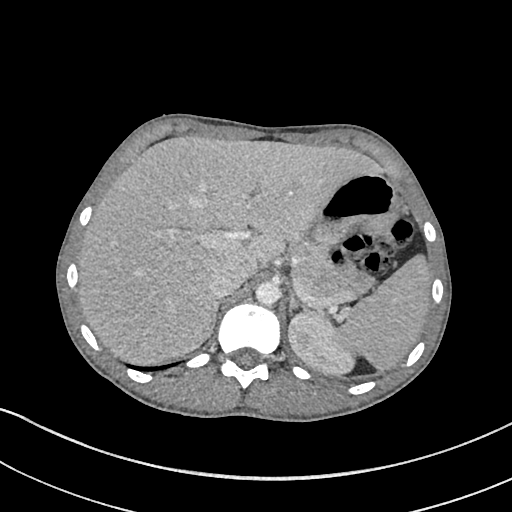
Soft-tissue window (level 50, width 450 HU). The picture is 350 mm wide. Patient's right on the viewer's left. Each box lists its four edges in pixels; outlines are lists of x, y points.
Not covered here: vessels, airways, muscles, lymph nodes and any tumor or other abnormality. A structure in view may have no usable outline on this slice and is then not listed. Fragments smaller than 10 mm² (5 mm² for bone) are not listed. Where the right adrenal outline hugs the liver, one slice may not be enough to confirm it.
Axial CT image, 16 y, male, contrast given.
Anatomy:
- Spinal canal: outline (244, 346) (256, 349) (260, 355) (259, 363) (254, 367) (248, 369) (242, 368) (233, 360) (234, 351)
- Liver: outline (179, 136) (346, 148) (371, 158) (383, 168) (383, 172) (357, 173) (340, 182) (324, 199) (301, 236) (234, 291) (215, 302) (208, 331) (196, 347) (168, 361) (138, 365) (115, 356) (88, 325) (79, 299) (80, 249) (88, 222) (114, 181) (146, 149)
- Spleen: outline (419, 253) (427, 263) (430, 276) (429, 302) (423, 328) (404, 357) (391, 368) (379, 370) (360, 354) (342, 346) (335, 339) (334, 332) (346, 322) (360, 301)
- Stomach: outline (368, 173) (385, 177) (399, 197) (401, 208) (391, 223) (371, 234) (352, 231) (341, 241) (332, 244) (313, 238) (310, 234) (312, 224) (329, 196) (349, 178)
- Pancreas: outline (306, 239) (319, 244) (327, 250) (327, 258) (331, 266) (336, 268) (356, 267) (373, 276) (375, 280) (370, 289) (361, 296) (355, 295) (347, 289) (342, 289) (321, 298) (306, 295) (299, 285) (295, 270) (296, 247)
- Large intestine: outline (400, 215) (411, 222) (414, 234) (408, 245) (399, 248) (395, 252) (389, 269) (384, 275) (376, 276) (355, 264) (336, 265) (331, 262) (330, 248) (342, 242) (350, 234) (354, 232) (369, 235) (377, 234) (389, 227)
- Left adrenal gland: outline (288, 286) (292, 288) (292, 291) (298, 301) (309, 310) (297, 308) (292, 311) (292, 316) (288, 315)
- Left kidney: outline (300, 312) (319, 314) (333, 324) (333, 339) (355, 358) (354, 365) (349, 371) (342, 374) (327, 373) (306, 364) (294, 353) (288, 339) (288, 326) (291, 319)
- Skeleton: left=67, top=264, right=77, bottom=287; left=80, top=207, right=91, bottom=225; outline (83, 325) (86, 326) (92, 333) (95, 338) (98, 349) (93, 348) (83, 336) (81, 332) (81, 327); outline (129, 369) (144, 374) (148, 374) (151, 376) (151, 379) (146, 382) (137, 382) (128, 375) (127, 371); outline (200, 354) (207, 354) (209, 357) (203, 365) (197, 367) (190, 367) (187, 365) (187, 363) (191, 359); outline (245, 303) (261, 306) (277, 318) (279, 341) (275, 348) (267, 354) (250, 346) (239, 347) (227, 353) (222, 349) (218, 339) (222, 320) (230, 309); outline (226, 360) (233, 362) (240, 369) (245, 371) (250, 370) (257, 365) (264, 364) (267, 368) (268, 377) (265, 380) (259, 377) (254, 378) (247, 386) (243, 387) (235, 376) (226, 376) (223, 374) (221, 367); left=293, top=366, right=309, bottom=379; left=349, top=382, right=374, bottom=394; outline (419, 343) (422, 343) (424, 346) (421, 355) (411, 365) (407, 365) (406, 364) (410, 353); left=424, top=222, right=435, bottom=241; left=432, top=279, right=442, bottom=302
- Outer skin contour: outline (169, 114) (206, 116) (256, 126) (360, 126) (381, 136) (400, 154) (437, 219) (451, 281) (449, 312) (441, 340) (418, 375) (392, 395) (352, 413) (313, 421) (278, 421) (246, 414) (196, 417) (164, 411) (127, 394) (89, 364) (68, 333) (58, 299) (56, 267) (62, 242) (76, 208) (111, 154) (139, 126)